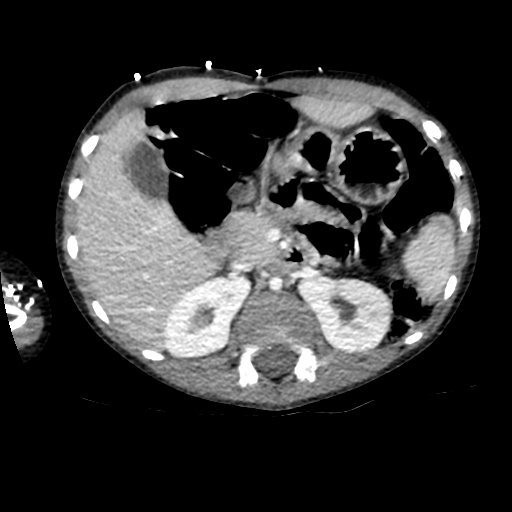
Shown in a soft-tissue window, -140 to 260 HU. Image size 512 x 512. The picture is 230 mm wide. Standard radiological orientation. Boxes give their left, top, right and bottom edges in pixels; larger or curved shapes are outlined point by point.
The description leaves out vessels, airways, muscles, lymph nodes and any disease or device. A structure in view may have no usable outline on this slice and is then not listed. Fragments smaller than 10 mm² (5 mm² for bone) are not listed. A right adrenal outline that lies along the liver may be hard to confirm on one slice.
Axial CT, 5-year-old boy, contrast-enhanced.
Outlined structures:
Spinal canal: outline (271, 344) (284, 345) (288, 347) (293, 352) (294, 355) (292, 366) (285, 373) (280, 375) (274, 376) (263, 372) (259, 368) (257, 363) (257, 356) (259, 351) (263, 347). Liver: outline (135, 109) (140, 111) (143, 136) (131, 138) (120, 151) (119, 168) (123, 177) (148, 202) (165, 201) (182, 227) (214, 259) (223, 263) (219, 270) (173, 302) (163, 327) (164, 348) (147, 345) (132, 337) (111, 317) (89, 279) (79, 241) (80, 199) (92, 158) (111, 128); outline (299, 96) (357, 102) (369, 105) (374, 108) (375, 111) (368, 117) (351, 125) (339, 128) (330, 127) (315, 120) (296, 106) (292, 99). Gallbladder: outline (135, 138) (141, 138) (150, 143) (159, 155) (165, 168) (165, 192) (163, 197) (158, 201) (152, 201) (142, 196) (129, 183) (122, 171) (122, 151) (125, 146). Spleen at outline (439, 215) (449, 216) (452, 220) (454, 254) (445, 282) (436, 296) (429, 300) (405, 271) (402, 257) (406, 247) (424, 225) (431, 218). The stomach is at outline (313, 126) (340, 137) (364, 126) (385, 133) (396, 144) (404, 161) (403, 177) (396, 190) (377, 203) (361, 203) (340, 190) (329, 167) (317, 173) (301, 168) (294, 158) (294, 146) (300, 135). The pancreas is at outline (263, 209) (278, 216) (288, 227) (286, 232) (278, 227) (272, 227) (265, 233) (265, 238) (268, 241) (278, 243) (279, 252) (269, 263) (254, 264) (238, 259) (236, 257) (235, 239) (225, 220) (238, 210) (256, 212). Duodenum: outline (217, 227) (226, 228) (233, 239) (235, 252) (232, 256) (227, 259) (218, 259) (210, 252) (206, 245) (206, 238) (208, 234) (214, 228); outline (288, 143) (292, 144) (291, 156) (296, 166) (296, 169) (293, 172) (286, 175) (277, 175) (270, 168) (271, 159) (273, 155) (282, 146); outline (290, 246) (299, 246) (302, 248) (308, 254) (309, 261) (305, 265) (296, 267) (276, 266) (274, 262) (277, 257). Small intestine: outline (155, 104) (166, 104) (168, 107) (169, 134) (161, 151) (159, 151) (149, 140) (146, 133) (143, 118) (143, 110); outline (242, 176) (250, 176) (261, 190) (289, 177) (314, 180) (363, 207) (391, 238) (383, 250) (374, 255) (340, 265) (322, 263) (295, 241) (286, 220) (269, 209) (258, 195) (246, 204) (233, 198) (231, 191). The large intestine is at outline (250, 92) (272, 94) (287, 100) (299, 114) (298, 126) (292, 134) (269, 144) (268, 154) (257, 168) (238, 176) (228, 191) (235, 203) (233, 209) (202, 237) (197, 237) (182, 223) (167, 195) (164, 153) (170, 137) (170, 107) (186, 98) (236, 96); outline (387, 115) (407, 119) (423, 134) (440, 156) (453, 187) (453, 205) (449, 211) (435, 213) (405, 233) (390, 231) (381, 220) (383, 206) (399, 189) (406, 173) (401, 148) (380, 123) (381, 118); outline (397, 276) (403, 276) (409, 279) (420, 293) (423, 299) (423, 314) (419, 322) (407, 335) (398, 339) (389, 340) (386, 338) (386, 333) (390, 327) (393, 314) (389, 285). Right and left kidneys: outline (218, 276) (229, 279) (242, 277) (251, 283) (247, 295) (232, 317) (226, 343) (216, 351) (200, 356) (173, 356) (164, 341) (166, 323) (173, 305) (192, 288); outline (310, 276) (354, 278) (367, 282) (386, 294) (390, 302) (389, 322) (375, 346) (362, 351) (346, 351) (328, 341) (315, 313) (298, 289) (300, 280). Bones at left=6, top=304, right=26, bottom=329; left=67, top=236, right=78, bottom=258; left=68, top=179, right=83, bottom=199; left=82, top=136, right=98, bottom=156; left=92, top=301, right=108, bottom=322; left=142, top=349, right=163, bottom=360; outline (247, 347) (257, 348) (250, 356) (250, 362) (258, 376) (255, 383) (247, 383) (244, 386) (242, 386) (239, 383) (240, 372) (238, 368) (241, 362) (242, 355); outline (301, 347) (309, 349) (312, 355) (315, 357) (315, 360) (318, 364) (314, 370) (315, 377) (312, 381) (306, 378) (301, 380) (294, 372) (294, 369) (301, 355); left=405, top=332, right=421, bottom=343; left=423, top=121, right=441, bottom=141; left=444, top=275, right=456, bottom=298; left=449, top=160, right=462, bottom=178; left=458, top=208, right=471, bottom=233. Skin surface: outline (1, 251) (11, 254) (29, 267) (43, 283) (49, 296) (51, 307) (49, 332) (43, 345) (32, 353) (25, 352) (18, 345) (1, 305) (3, 300) (0, 281); outline (200, 65) (257, 76) (304, 69) (367, 74) (401, 88) (444, 124) (473, 177) (479, 203) (479, 243) (473, 273) (457, 309) (423, 350) (391, 371) (334, 397) (292, 409) (259, 410) (207, 401) (162, 383) (125, 359) (88, 324) (64, 287) (55, 244) (56, 202) (72, 148) (92, 115) (123, 84) (161, 69).